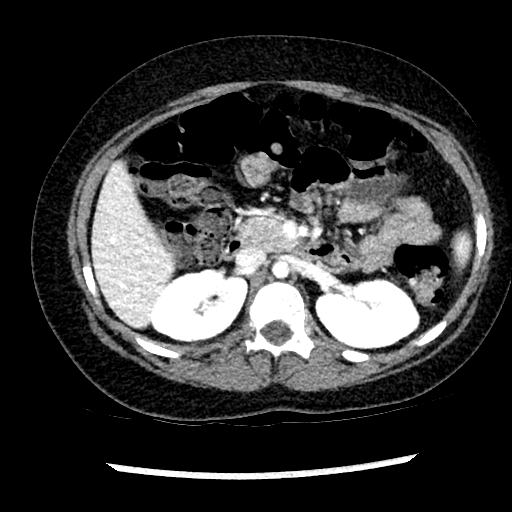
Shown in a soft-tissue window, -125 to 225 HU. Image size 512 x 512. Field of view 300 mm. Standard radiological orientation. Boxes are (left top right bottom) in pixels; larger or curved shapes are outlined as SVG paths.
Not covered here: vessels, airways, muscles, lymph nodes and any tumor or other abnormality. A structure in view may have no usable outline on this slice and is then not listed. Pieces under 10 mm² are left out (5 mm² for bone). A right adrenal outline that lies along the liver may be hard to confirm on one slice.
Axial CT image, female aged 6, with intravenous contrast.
Anatomy:
Spinal canal: outline M273 320H280L286 322L293 329L294 333L293 336L287 342L277 346L268 342L260 332L261 327L265 323Z
Liver: outline M119 159L124 164L139 207L172 267L153 300L148 322L140 328L128 324L113 311L102 292L92 260V230L97 205L108 171Z
Spleen: outline M459 228H467L472 233L471 258L465 271L460 276H458L455 273L449 254L450 240L454 232Z
Pancreas: outline M253 216H266L280 221L282 231L296 243V247L291 251L286 252H267L246 244L239 237L237 231L242 222Z
Duodenum: outline M234 236H236L244 245L231 260L226 261L223 258L224 249L229 240Z
Small intestine: outline M312 144L336 148L351 165L382 164L398 174H411L413 179L407 193L418 192L428 203L442 231L439 240H400L389 254L390 265L371 271H356L332 266L319 259L301 257L299 250L308 242H355L370 228L367 221L339 223L329 207L302 213L288 203V177L299 164L303 148Z; (319 119 333 132)
Large intestine: outline M235 90H243L264 104L279 92H288L296 97L315 92L385 110L419 130L431 146L426 153L417 155L393 141L382 161L356 163L346 156L347 134L344 130L325 117L319 121H305L297 114L290 122L292 133L302 142L297 164L255 191L242 187L235 180L232 172L234 161L221 169L215 178L233 203L231 235L223 245L218 265L183 267L171 259L151 221H162L172 215L193 219L197 210L172 209L154 197L139 193L132 184L127 167L136 155V140L143 131L191 106Z; outline M401 242L440 244L445 249L451 269L445 281L447 295L439 306L430 308L419 304L395 269L392 263V253Z
Right kidney: outline M206 269L215 270L222 277L236 276L246 282L245 298L230 324L216 335L197 340L175 339L156 329L151 321V312L162 290L183 275Z
Left kidney: outline M372 279L385 280L400 288L413 305L419 322L412 331L389 345L355 347L332 335L316 311V301L321 295L330 293L353 297L360 283Z
Bones: (83 266 95 293); outline M137 338L171 350L177 353L178 355L176 357H169L152 353L143 348L138 343L136 339Z; outline M275 282L292 286L301 297L305 314V333L313 343L307 357L291 350H282L275 355L267 349L247 348L246 341L253 342L257 333L256 328L250 324L252 321L250 307L259 290Z with a hole M274 319H282L289 324L294 332L292 337L280 346H274L267 342L258 331L265 323Z; (342 350 368 361); (417 322 445 345); outline M480 215L483 218L486 227L485 246L483 249V253L481 255L478 251L477 246V220Z
Skin surface: outline M256 34L329 38L382 50L417 66L453 95L473 122L489 153L510 213V292L474 352L444 381L409 401L328 415L273 412L221 421L155 419L124 407L95 386L72 361L52 331L36 293L30 258L38 195L48 170L76 125L93 103L121 77L156 56L188 44Z